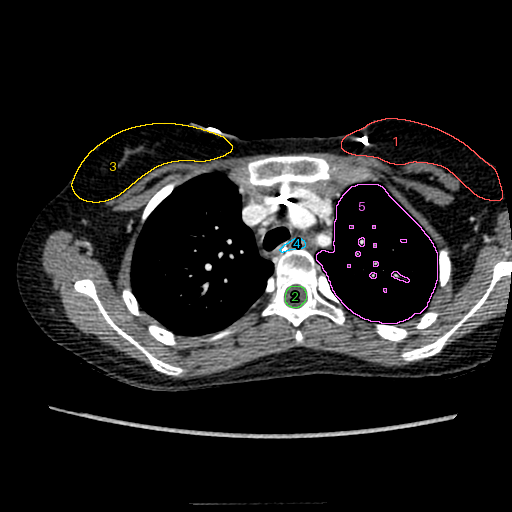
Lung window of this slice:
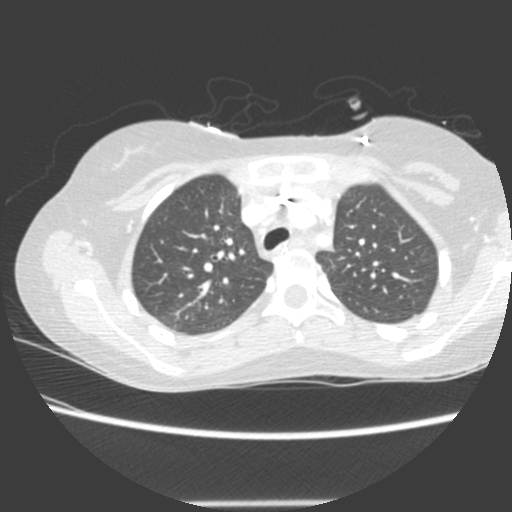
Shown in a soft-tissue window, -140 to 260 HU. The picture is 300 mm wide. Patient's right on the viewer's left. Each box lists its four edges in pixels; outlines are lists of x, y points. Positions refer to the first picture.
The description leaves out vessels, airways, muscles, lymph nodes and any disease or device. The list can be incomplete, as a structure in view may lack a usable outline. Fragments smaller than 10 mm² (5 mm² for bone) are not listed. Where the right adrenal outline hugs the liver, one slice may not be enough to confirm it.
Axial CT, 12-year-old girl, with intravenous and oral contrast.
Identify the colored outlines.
1: left breast
2: spinal canal
3: right breast
4: esophagus
5: left lung
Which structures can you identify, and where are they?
[{"structure": "right breast", "location": ["outline (152, 123) (201, 128) (223, 136) (232, 149) (210, 160) (179, 160) (159, 165) (119, 195) (105, 201) (86, 201) (74, 193) (72, 180) (91, 150) (122, 130)"]},
{"structure": "right lung", "location": ["outline (205, 174) (220, 174) (236, 188) (241, 199) (241, 221) (253, 235) (257, 254) (270, 262) (273, 269) (261, 293) (236, 319) (215, 331) (189, 335) (165, 325) (142, 306) (132, 285) (132, 260) (136, 243) (150, 215) (177, 188) with a hole (207, 261) (212, 265) (210, 272) (203, 268) with a hole (208, 280) (210, 287) (199, 298) (201, 289) (198, 286)"]},
{"structure": "esophagus", "location": ["left=279, top=237, right=305, bottom=252"]},
{"structure": "spinal canal", "location": ["outline (290, 286) (301, 286) (304, 288) (306, 292) (305, 301) (298, 307) (291, 307) (287, 305) (285, 302) (285, 293)"]},
{"structure": "left lung", "location": ["outline (357, 184) (382, 186) (421, 227) (437, 252) (437, 280) (427, 306) (420, 313) (397, 323) (370, 321) (353, 313) (335, 295) (326, 273) (316, 260) (316, 254) (321, 250) (334, 250) (336, 205) (342, 195) with a hole (394, 271) (409, 280) (395, 278) (391, 275)"]},
{"structure": "left breast", "location": ["outline (385, 118) (426, 124) (463, 142) (495, 169) (502, 198) (489, 200) (477, 196) (440, 165) (415, 161) (394, 164) (377, 157) (351, 154) (341, 148) (341, 141) (346, 135)"]},
{"structure": "skeleton", "location": ["outline (83, 279) (88, 279) (92, 282) (96, 291) (97, 298) (103, 309) (118, 328) (130, 336) (133, 340) (156, 359) (165, 364) (180, 368) (182, 370) (174, 374) (163, 372) (156, 369) (152, 365) (148, 357) (139, 348) (118, 333) (106, 321) (100, 312) (97, 304) (90, 296) (79, 292) (75, 289) (74, 284) (77, 281)", "left=123, top=290, right=138, bottom=315", "outline (169, 185) (172, 186) (171, 191) (144, 218) (143, 214) (148, 202) (160, 190)", "outline (153, 325) (171, 333) (174, 342) (169, 345) (156, 339) (149, 330) (150, 327)", "outline (289, 156) (306, 156) (324, 160) (328, 166) (327, 173) (329, 177) (326, 179) (305, 182) (293, 180) (278, 181) (250, 179) (248, 166) (252, 162) (267, 158)", "outline (280, 259) (285, 264) (290, 264) (297, 270) (301, 269) (309, 272) (314, 269) (317, 279) (320, 276) (325, 278) (330, 291) (337, 301) (325, 296) (318, 285) (315, 287) (316, 293) (325, 302) (328, 302) (342, 312) (344, 318) (342, 323) (340, 324) (326, 315) (316, 313) (307, 316) (297, 325) (294, 325) (287, 318) (275, 312) (268, 315) (263, 314) (264, 310) (274, 302) (277, 291) (277, 262) with a hole (293, 283) (299, 283) (307, 290) (307, 301) (297, 309) (289, 308) (283, 302) (285, 289)", "left=267, top=279, right=274, bottom=291", "outline (293, 250) (307, 252) (312, 257) (313, 263) (312, 264) (305, 256) (301, 254) (292, 253) (290, 255) (286, 255) (287, 252)", "outline (380, 325) (389, 325) (396, 328) (400, 328) (404, 330) (406, 334) (399, 340) (395, 341) (386, 339) (379, 333)", "outline (500, 261) (510, 262) (510, 272) (508, 276) (502, 276) (493, 285) (484, 302) (472, 315) (469, 316) (454, 330) (444, 342) (441, 348) (432, 355) (418, 357) (409, 360) (406, 359) (403, 354) (406, 352) (422, 348) (435, 342) (450, 331) (464, 318) (486, 293) (493, 278) (494, 266)", "left=417, top=313, right=436, bottom=328", "outline (441, 252) (446, 252) (446, 257) (450, 263) (449, 276) (444, 285) (442, 285) (440, 281) (439, 255)"]},
{"structure": "outer skin contour", "location": ["outline (384, 118) (414, 120) (456, 136) (484, 158) (499, 179) (505, 203) (510, 209) (510, 302) (503, 314) (495, 344) (478, 367) (462, 373) (412, 381) (305, 374) (206, 389) (156, 391) (129, 385) (97, 371) (51, 339) (28, 312) (16, 279) (22, 243) (40, 211) (64, 187) (82, 159) (107, 136) (148, 122) (189, 124) (193, 121) (235, 134) (239, 139) (325, 137) (347, 134)"]}]